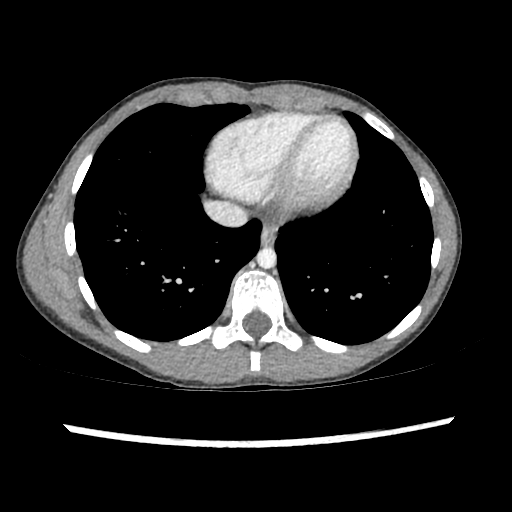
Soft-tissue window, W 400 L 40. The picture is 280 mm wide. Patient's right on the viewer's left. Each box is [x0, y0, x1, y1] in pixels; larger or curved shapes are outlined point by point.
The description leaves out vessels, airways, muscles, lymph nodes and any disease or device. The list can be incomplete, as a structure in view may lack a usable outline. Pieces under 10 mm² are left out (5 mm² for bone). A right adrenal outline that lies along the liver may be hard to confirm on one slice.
Pediatric CT, axial slice, female, 10 years old, IV contrast given.
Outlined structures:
[{"structure": "spinal canal", "location": ["[242, 310, 271, 338]"]},
{"structure": "right lung", "location": ["outline 156,104 186,108 219,104 247,107 244,115 220,127 207,140 201,152 203,186 195,195 203,212 218,226 241,228 253,220 261,226 257,250 231,278 219,314 208,325 188,335 165,340 129,333 104,314 86,280 74,226 78,191 102,143 127,118 with a hole 162,274 173,279 179,276 183,283 179,286 174,282 163,284"]},
{"structure": "left lung", "location": ["outline 347,113 358,116 403,153 417,179 433,233 429,278 421,298 390,329 362,343 339,343 315,335 300,324 284,292 276,252 276,239 282,228 329,210 352,187 360,159 360,145 with a hole 356,291 363,294 362,298 351,300 349,295"]},
{"structure": "heart", "location": ["outline 278,110 339,115 347,121 355,136 358,156 349,185 333,203 314,213 275,213 244,205 218,195 206,181 203,167 205,152 220,130 242,117"]},
{"structure": "esophagus", "location": ["[261, 224, 276, 247]"]},
{"structure": "bones", "location": ["[64, 223, 75, 255]", "[72, 155, 91, 193]", "[78, 277, 95, 308]", "outline 116,331 123,332 137,338 140,341 147,344 150,347 150,349 146,352 140,352 126,345 117,338 115,334", "[179, 327, 211, 346]", "outline 253,270 263,272 276,282 282,301 283,322 287,329 301,340 301,345 296,350 291,350 276,341 261,340 272,326 272,321 256,305 242,318 242,327 252,338 250,340 237,339 223,348 217,348 213,344 214,330 227,326 232,320 231,302 236,280 243,273", "[250, 352, 260, 370]", "[313, 337, 346, 353]", "[365, 114, 393, 138]", "outline 418,306 420,307 420,313 414,322 397,335 393,337 388,337 388,335 401,321", "[420, 178, 434, 206]", "[431, 238, 441, 267]"]},
{"structure": "skin surface", "location": ["outline 200,76 247,82 301,80 341,88 359,96 382,113 434,166 453,199 459,217 459,259 447,293 432,319 392,357 361,375 322,385 291,389 183,389 149,379 78,343 47,321 29,301 17,272 18,245 32,212 72,147 106,112 134,92 163,80"]}]